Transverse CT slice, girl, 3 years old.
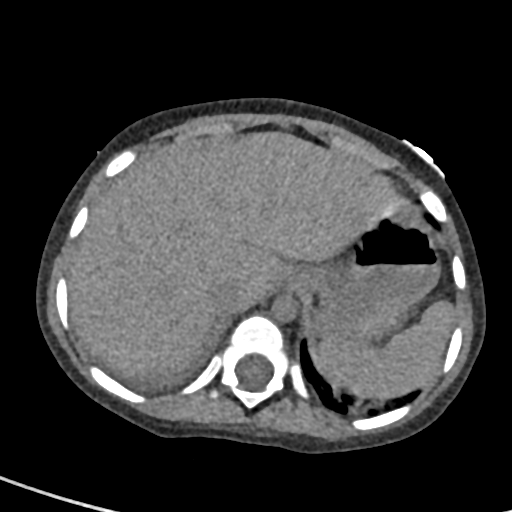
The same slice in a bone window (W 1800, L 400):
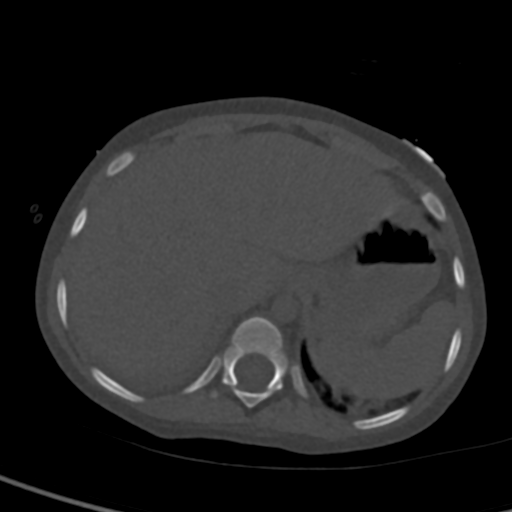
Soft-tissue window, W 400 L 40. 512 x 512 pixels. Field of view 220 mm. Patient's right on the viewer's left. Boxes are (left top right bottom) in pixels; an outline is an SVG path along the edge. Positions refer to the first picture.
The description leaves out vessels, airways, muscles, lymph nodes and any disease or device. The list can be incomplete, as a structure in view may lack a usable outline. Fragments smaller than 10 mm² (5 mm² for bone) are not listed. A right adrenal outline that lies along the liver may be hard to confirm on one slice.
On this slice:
- Liver: outline M255 134L287 135L347 156L386 179L393 187V199L388 208L363 226L338 254L329 258L295 261L268 293L228 313L185 368L161 376H136L110 367L82 342L70 306L72 260L92 213L125 173L152 156L185 146Z
- Spinal canal: outline M252 354L259 355L265 358L272 367V373L270 378L267 382L262 385H251L244 383L239 378L236 371L237 365L240 360L245 356Z
- Esophagus: outline M306 265L317 267L320 271V278L314 290H309L301 287L296 283L294 278V271Z
- Left lung: (301 346 319 382); (322 391 343 411)
- Stomach: outline M397 197L410 202L437 246L440 272L435 284L414 312L387 333L360 339L319 335L314 329V316L323 275L367 226L391 208Z
- Spleen: outline M443 300L454 305L455 320L437 369L421 385L390 397H364L347 391L326 373L319 354L321 341L337 339L376 350L384 348L396 334L413 327L427 306Z
- Skeleton: (56 280 67 325); (70 208 87 236); outline M93 368L98 369L127 390L140 396L143 400L131 401L106 389L92 375L91 371Z; (106 152 133 175); outline M256 316L269 321L280 334V351L286 360L285 372L281 378L282 387L249 407L234 393L230 385L223 383L224 366L221 364L205 384L191 392H184L215 357L223 359L225 352L233 344L232 337L237 328L244 321Z with a hole M251 351L263 353L274 365V375L264 392L250 393L235 387L237 383L234 373L235 363L245 353Z; (291 366 305 396); outline M404 407L408 409L400 418L385 425L368 429H361L354 425V422L358 420L373 418Z; (421 192 445 220); (444 329 461 371); (453 257 464 287)
- Outer skin contour: outline M250 97L283 98L328 108L413 144L441 171L463 214L483 283V340L475 362L454 399L435 420L408 437L360 450L306 454L220 439L160 436L120 417L84 393L64 372L46 343L36 307L42 253L60 207L94 157L123 129L156 112L201 102Z